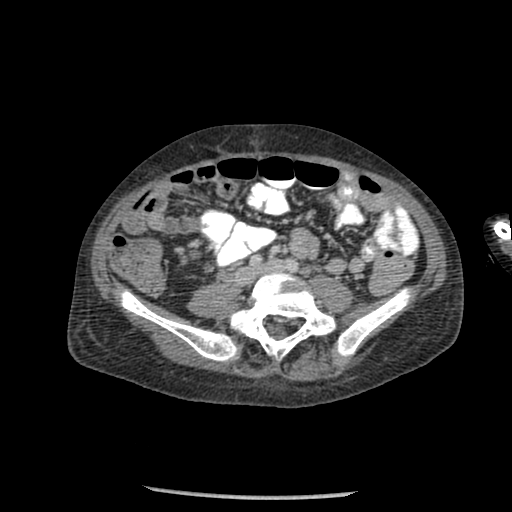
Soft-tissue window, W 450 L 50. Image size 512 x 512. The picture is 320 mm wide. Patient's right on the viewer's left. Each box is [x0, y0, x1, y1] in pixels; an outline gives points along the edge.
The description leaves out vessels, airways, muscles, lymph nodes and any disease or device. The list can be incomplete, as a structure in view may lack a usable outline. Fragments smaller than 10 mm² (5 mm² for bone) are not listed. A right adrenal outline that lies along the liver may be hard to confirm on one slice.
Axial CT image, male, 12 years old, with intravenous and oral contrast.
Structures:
The large intestine is at outline 115,233 122,234 129,239 149,237 159,241 162,248 159,265 166,279 165,288 160,295 148,295 112,271 108,262 108,241; [368, 249, 414, 297]. Small intestine: outline 271,154 345,166 372,177 399,201 415,223 421,240 418,249 407,256 399,249 383,245 362,271 326,270 324,266 333,258 344,258 349,262 354,258 372,233 379,215 369,213 362,225 346,225 337,231 332,206 320,192 305,188 297,181 287,191 290,210 279,216 267,215 246,205 245,198 253,185 250,181 240,181 236,195 230,201 220,197 211,182 193,183 187,193 175,189 171,192 165,211 168,216 188,216 214,209 228,212 251,225 278,231 279,236 274,242 226,265 215,264 207,239 199,233 161,233 148,229 140,235 130,235 120,227 120,219 130,205 173,172 227,157; [288, 226, 321, 261]. Bones at outline 125,291 129,292 150,311 160,317 228,337 236,349 234,354 224,360 203,356 175,333 150,319 126,309 122,305 122,294; outline 274,273 286,274 293,278 280,284 280,293 306,291 313,297 317,309 331,317 335,325 325,334 312,333 301,339 279,361 270,355 257,339 251,338 231,324 233,314 249,310 254,306 256,300 252,292 256,283 263,276 with a hole 268,314 301,316 306,321 295,333 281,340 275,340 267,334 262,325 263,318; outline 404,289 407,291 408,297 406,304 401,309 392,314 366,335 352,353 343,355 338,351 338,340 340,336 354,322 377,309; [494, 221, 510, 239]. The skin surface is at outline 228,124 298,124 327,130 382,158 429,198 455,238 463,274 461,325 456,338 443,352 424,365 357,395 299,408 180,399 96,371 73,357 67,343 68,318 78,254 93,217 115,188 152,154 192,132; [484, 216, 511, 269].